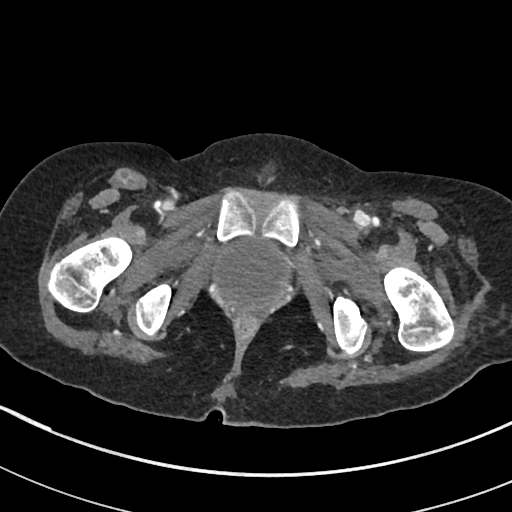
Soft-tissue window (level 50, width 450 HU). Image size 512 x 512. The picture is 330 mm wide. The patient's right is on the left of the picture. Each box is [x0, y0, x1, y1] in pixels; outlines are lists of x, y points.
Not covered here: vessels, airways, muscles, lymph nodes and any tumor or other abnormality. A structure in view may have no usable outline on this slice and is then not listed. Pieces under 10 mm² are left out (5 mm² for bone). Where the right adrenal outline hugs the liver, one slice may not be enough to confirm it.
Axial CT, female, 11 years old, with contrast.
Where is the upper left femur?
Outline 395,268 409,270 416,274 429,283 441,298 453,326 451,338 444,345 430,350 415,351 406,348 399,341 400,317 384,288 385,275.
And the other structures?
- Upper right femur: outline 115,237 125,241 130,248 131,260 127,267 101,289 99,302 92,310 74,311 62,305 48,288 54,265 87,244
- Bladder: outline 248,237 274,244 282,252 288,265 288,278 281,291 260,304 229,299 220,292 214,278 215,264 220,253 237,240
- Rectum: [236, 317, 255, 340]
- Remaining bones: [136, 284, 171, 335]; [217, 190, 256, 240]; [261, 201, 298, 246]; [333, 297, 366, 354]
- Body surface (skin): outline 254,133 281,134 306,140 364,170 411,172 466,180 509,197 510,362 486,367 448,396 422,407 340,425 274,429 235,427 214,418 184,421 114,405 26,369 1,350 0,209 36,165 60,150 90,142 140,142 157,146 174,156 185,157 221,140